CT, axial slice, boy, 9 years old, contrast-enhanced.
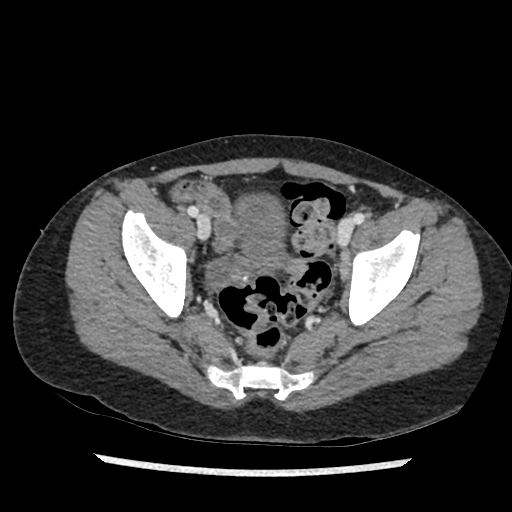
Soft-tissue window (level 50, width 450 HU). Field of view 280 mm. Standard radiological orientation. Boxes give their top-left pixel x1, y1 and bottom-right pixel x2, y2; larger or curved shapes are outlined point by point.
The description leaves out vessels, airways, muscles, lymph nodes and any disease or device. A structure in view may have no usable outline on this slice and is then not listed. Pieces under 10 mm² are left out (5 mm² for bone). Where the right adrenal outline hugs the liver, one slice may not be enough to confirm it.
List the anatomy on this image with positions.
| Organ or tissue | Where |
|---|---|
| Small intestine | outline [183, 179, 196, 179, 210, 184, 221, 190, 229, 200, 232, 213, 239, 225, 236, 236, 237, 248, 256, 268, 249, 281, 225, 283, 212, 295, 208, 293, 204, 284, 204, 275, 209, 261, 217, 255, 219, 248, 214, 240, 213, 221, 209, 215, 195, 203, 170, 202, 171, 189] |
| Large intestine | outline [284, 179, 319, 181, 334, 186, 348, 196, 349, 210, 336, 226, 333, 280, 329, 290, 302, 322, 284, 332, 278, 353, 268, 359, 259, 359, 248, 353, 242, 335, 220, 313, 216, 294, 224, 286, 249, 283, 260, 270, 278, 271, 287, 266, 289, 223, 279, 196, 264, 189, 251, 189, 235, 195, 238, 188, 247, 184, 279, 184] |
| Urinary bladder | outline [253, 191, 269, 192, 275, 195, 283, 208, 287, 224, 284, 243, 286, 263, 281, 268, 264, 269, 256, 266, 244, 255, 239, 246, 238, 235, 241, 223, 233, 206, 242, 195] |
| Bones | outline [129, 210, 142, 213, 150, 229, 160, 239, 184, 251, 186, 257, 184, 304, 175, 317, 168, 315, 153, 300, 128, 263, 122, 243, 122, 226]; outline [211, 366, 224, 372, 233, 372, 243, 366, 265, 366, 279, 368, 290, 375, 310, 372, 313, 376, 311, 382, 306, 387, 292, 390, 282, 400, 274, 395, 279, 391, 278, 388, 252, 386, 244, 386, 243, 392, 245, 395, 237, 399, 229, 389, 219, 387, 211, 381, 208, 375, 208, 369]; outline [403, 230, 419, 235, 416, 256, 409, 277, 393, 299, 373, 317, 357, 325, 349, 316, 353, 261, 359, 253, 389, 243] |
| Skin surface | outline [240, 134, 322, 138, 376, 156, 454, 199, 477, 219, 510, 258, 510, 298, 497, 338, 476, 384, 454, 413, 430, 425, 383, 439, 347, 439, 311, 446, 217, 443, 175, 436, 129, 419, 92, 399, 53, 387, 31, 371, 14, 334, 14, 297, 24, 261, 57, 211, 86, 185, 119, 166, 195, 142] |